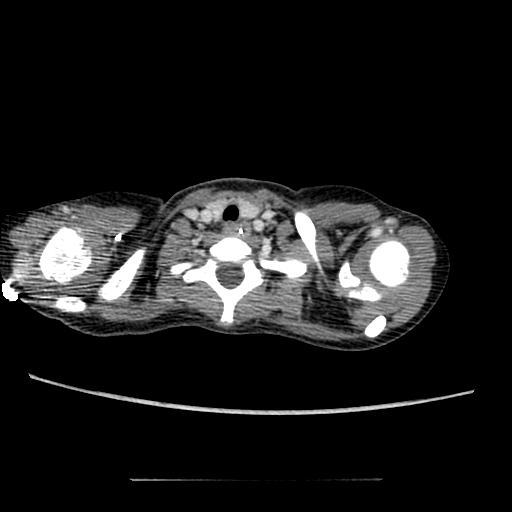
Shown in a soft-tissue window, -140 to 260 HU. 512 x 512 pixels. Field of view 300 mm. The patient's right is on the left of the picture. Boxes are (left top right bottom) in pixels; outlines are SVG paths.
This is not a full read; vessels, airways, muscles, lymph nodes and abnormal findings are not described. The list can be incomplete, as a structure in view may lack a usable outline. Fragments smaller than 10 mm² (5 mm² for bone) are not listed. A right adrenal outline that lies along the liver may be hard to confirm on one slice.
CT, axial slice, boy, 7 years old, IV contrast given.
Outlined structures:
[{"structure": "spinal canal", "location": ["(216 263 243 287)"]},
{"structure": "esophagus", "location": ["(223 221 251 236)"]},
{"structure": "bones", "location": ["(39 227 91 282)", "(55 297 85 311)", "outline M138 250H143L142 257L129 285L119 296L114 299L107 300L100 294V289Z", "(171 263 191 274)", "outline M209 259L216 263L215 276L218 282L227 289H233L242 282L244 279L243 264L247 260H251L261 274L262 282L244 294L236 302L233 309L232 321L230 322L221 320L224 304L218 294L206 282L202 280L186 281L183 277L189 270H194L203 266Z", "(210 237 250 261)", "(260 259 306 278)", "outline M298 212L304 213L314 225V244L317 261L309 252L297 230L295 224V215Z", "(339 263 360 287)", "outline M365 285H368L371 288H373L380 295V297L378 299L371 301L357 297H351L349 295L350 291H359Z", "(365 315 385 337)", "(370 241 409 286)"]},
{"structure": "skin surface", "location": ["outline M219 178H251L292 187L352 186L419 216L435 231L447 251V279L438 299L418 323L393 341L365 351H338L278 335L227 334L198 327L98 337L71 329L1 293V221L7 216L105 191L168 196L188 186Z"]}]